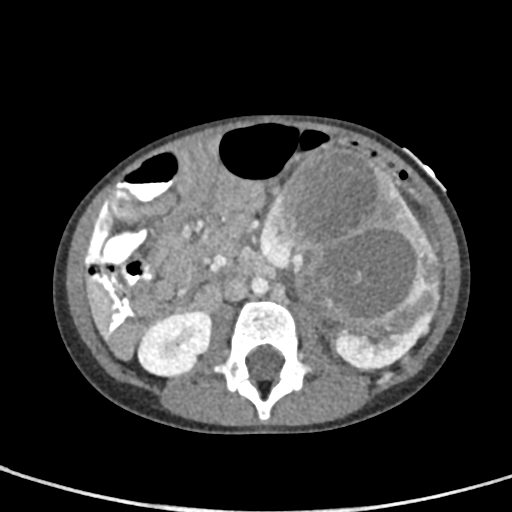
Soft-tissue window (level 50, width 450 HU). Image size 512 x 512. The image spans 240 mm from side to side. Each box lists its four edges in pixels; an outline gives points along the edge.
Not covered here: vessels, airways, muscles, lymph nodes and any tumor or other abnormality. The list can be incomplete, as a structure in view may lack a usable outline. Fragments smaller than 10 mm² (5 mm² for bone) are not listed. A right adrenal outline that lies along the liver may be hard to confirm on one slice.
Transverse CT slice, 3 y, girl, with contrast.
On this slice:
[{"structure": "liver", "location": ["outline (86, 277) (90, 278) (95, 282) (103, 290) (109, 300) (110, 316) (106, 340) (100, 334) (92, 317) (85, 286)"]},
{"structure": "small intestine", "location": ["outline (213, 134) (219, 134) (216, 155) (220, 166) (238, 179) (262, 184) (265, 205) (243, 235) (243, 244) (235, 258) (236, 272) (221, 286) (219, 307) (212, 312) (204, 309) (182, 311) (189, 290) (177, 282) (173, 296) (166, 300) (174, 305) (172, 312) (150, 323) (143, 330) (131, 359) (123, 360) (110, 348) (108, 341) (136, 318) (132, 303) (134, 289) (142, 283) (152, 283) (157, 272) (153, 263) (135, 249) (119, 262) (84, 262) (101, 208) (110, 193) (121, 202) (136, 205) (146, 205) (159, 198) (172, 187) (181, 170) (175, 149) with a hole (208, 214) (212, 234) (194, 244) (185, 241) (180, 234) (180, 225) with a hole (219, 252) (226, 256) (227, 265) (217, 274) (193, 264) (199, 255)"]},
{"structure": "large intestine", "location": ["outline (132, 252) (138, 252) (151, 264) (154, 270) (154, 278) (152, 281) (139, 282) (133, 287) (130, 302) (134, 317) (111, 335) (109, 334) (112, 315) (110, 297) (95, 280) (84, 272) (84, 268) (90, 262) (103, 263) (108, 261) (116, 264) (123, 261)", "left=113, top=151, right=179, bottom=203", "outline (259, 121) (277, 121) (322, 130) (367, 144) (401, 166) (409, 174) (411, 186) (407, 191) (403, 190) (373, 159) (347, 146) (332, 146) (313, 153) (298, 151) (290, 157) (282, 171) (271, 179) (254, 181) (240, 178) (222, 165) (218, 141) (229, 129)"]},
{"structure": "right kidney", "location": ["outline (190, 311) (206, 312) (210, 317) (211, 331) (206, 351) (198, 357) (192, 369) (179, 375) (163, 377) (146, 371) (137, 358) (138, 346) (146, 330) (167, 316)"]},
{"structure": "left kidney", "location": ["outline (334, 147) (359, 152) (383, 170) (429, 240) (441, 268) (442, 289) (431, 319) (407, 352) (380, 369) (363, 369) (344, 360) (335, 348) (340, 326) (299, 301) (294, 278) (304, 262) (301, 252) (292, 254) (284, 269) (267, 263) (260, 252) (264, 221) (291, 173) (308, 157)"]},
{"structure": "skeleton", "location": ["outline (250, 302) (273, 302) (288, 311) (294, 323) (296, 357) (307, 369) (303, 374) (301, 387) (279, 398) (269, 409) (266, 419) (260, 418) (251, 400) (237, 389) (231, 391) (228, 388) (226, 375) (222, 371) (215, 370) (217, 366) (223, 366) (228, 361) (236, 323) (242, 309) with a hole (261, 343) (270, 343) (285, 358) (280, 372) (281, 379) (265, 402) (259, 398) (248, 381) (244, 362) (246, 354)"]},
{"structure": "outer skin contour", "location": ["outline (271, 115) (315, 116) (369, 128) (402, 146) (431, 169) (455, 209) (469, 256) (469, 297) (457, 338) (435, 374) (410, 397) (382, 413) (335, 429) (309, 433) (226, 435) (179, 429) (137, 415) (105, 397) (82, 374) (60, 334) (54, 312) (52, 278) (66, 225) (82, 199) (111, 170) (165, 136) (215, 120)"]}]